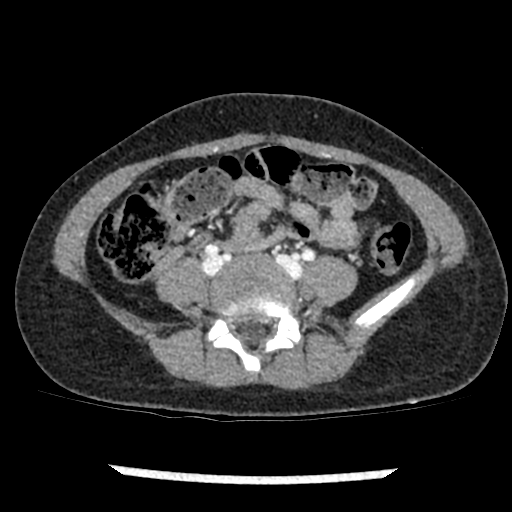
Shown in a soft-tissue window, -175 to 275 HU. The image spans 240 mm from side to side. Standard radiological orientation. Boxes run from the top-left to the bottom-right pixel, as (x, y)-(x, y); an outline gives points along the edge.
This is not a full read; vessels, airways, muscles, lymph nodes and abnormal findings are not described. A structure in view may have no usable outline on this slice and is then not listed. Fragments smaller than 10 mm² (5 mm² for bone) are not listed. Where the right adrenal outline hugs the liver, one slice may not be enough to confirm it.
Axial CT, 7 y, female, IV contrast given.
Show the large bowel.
Outline (146, 179) (154, 182) (155, 203) (174, 226) (170, 248) (181, 245) (183, 252) (156, 279) (150, 276) (143, 281) (131, 283) (115, 276) (110, 263) (101, 258) (96, 246) (96, 234) (101, 216) (108, 211) (115, 212) (125, 196); (186, 229)-(213, 253); (361, 215)-(412, 275).
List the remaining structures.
- Small bowel: outline (271, 144) (294, 148) (309, 160) (343, 162) (353, 167) (358, 176) (368, 177) (375, 183) (370, 206) (365, 211) (357, 209) (353, 213) (361, 239) (352, 249) (339, 250) (314, 241) (303, 242) (286, 237) (256, 251) (224, 251) (215, 240) (232, 237) (235, 215) (248, 201) (243, 196) (235, 196) (191, 225) (177, 223) (164, 209) (163, 201) (167, 194) (190, 171) (212, 165) (223, 153) (235, 152) (242, 158) (250, 148)
- Bone: outline (219, 320) (225, 323) (227, 329) (238, 340) (243, 350) (246, 353) (254, 356) (258, 360) (259, 367) (257, 370) (247, 369) (242, 359) (236, 352) (226, 347) (217, 347) (209, 338) (208, 334) (210, 330) (214, 324); outline (260, 299) (278, 302) (284, 305) (296, 321) (299, 331) (299, 338) (290, 347) (282, 347) (272, 350) (268, 350) (266, 348) (267, 342) (276, 334) (279, 321) (276, 317) (268, 315) (256, 306) (256, 302); outline (409, 280) (412, 280) (413, 284) (410, 290) (398, 304) (369, 325) (362, 325) (357, 322) (358, 318) (362, 314)
- Body surface (skin): outline (242, 92) (311, 96) (351, 108) (412, 145) (450, 176) (474, 202) (495, 242) (510, 283) (510, 298) (491, 353) (469, 383) (448, 395) (405, 405) (300, 417) (244, 418) (129, 407) (89, 399) (63, 388) (39, 366) (18, 325) (15, 287) (26, 241) (47, 201) (77, 170) (156, 118) (203, 98)